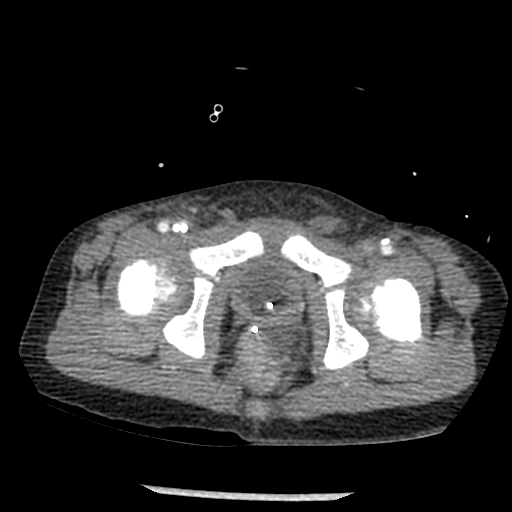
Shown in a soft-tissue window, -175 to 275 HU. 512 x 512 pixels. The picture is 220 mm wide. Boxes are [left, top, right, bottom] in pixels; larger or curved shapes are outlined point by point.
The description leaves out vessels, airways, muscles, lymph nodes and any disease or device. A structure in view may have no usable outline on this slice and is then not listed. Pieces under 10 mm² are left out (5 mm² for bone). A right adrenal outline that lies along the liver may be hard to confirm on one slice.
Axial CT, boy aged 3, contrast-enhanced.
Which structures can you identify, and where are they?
| Structure | Location |
|---|---|
| Urinary bladder | outline 270,256 280,258 293,267 300,281 301,299 294,312 286,317 274,320 257,319 248,315 238,305 234,294 234,284 239,273 248,264 259,258 |
| Rectum | outline 250,324 259,324 268,332 280,359 281,376 279,383 273,390 267,393 260,394 249,390 242,380 237,367 236,346 238,338 242,330 |
| Right femoral head | [117, 259, 176, 315] |
| Left femoral head | [360, 297, 369, 315]; outline 397,278 410,283 419,299 421,335 413,341 391,339 384,336 376,328 376,314 372,292 384,280 |
| Other bones | outline 196,277 204,278 212,284 203,318 204,353 199,358 179,350 166,339 163,332 166,324 172,318 177,315 183,315 191,307 194,299 194,278; outline 248,231 254,232 260,237 263,246 263,251 260,254 248,257 239,263 222,266 217,270 214,276 204,273 194,265 190,256 190,252 192,250 225,243; outline 295,235 302,236 326,255 337,258 348,264 350,268 348,276 339,283 327,287 324,286 319,274 304,269 282,252 284,242 291,236; outline 336,289 343,290 344,292 342,311 345,321 365,338 368,347 366,353 362,357 343,367 330,369 326,367 323,361 330,335 325,296 328,292 |
| Skin surface | outline 242,180 298,182 329,190 390,218 448,235 476,250 495,267 509,294 507,308 479,379 446,425 430,435 404,441 357,445 262,445 217,432 150,428 109,419 57,401 39,388 25,364 21,341 44,272 61,241 80,224 105,212 171,194 |